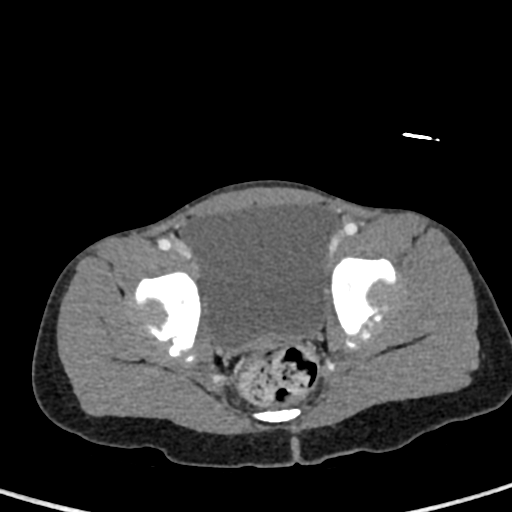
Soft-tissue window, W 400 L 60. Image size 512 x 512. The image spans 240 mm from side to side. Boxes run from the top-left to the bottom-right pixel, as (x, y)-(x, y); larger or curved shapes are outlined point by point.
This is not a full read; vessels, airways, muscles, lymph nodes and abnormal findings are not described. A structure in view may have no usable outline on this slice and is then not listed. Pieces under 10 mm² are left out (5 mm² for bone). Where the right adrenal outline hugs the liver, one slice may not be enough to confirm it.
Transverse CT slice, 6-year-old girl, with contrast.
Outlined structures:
Urinary bladder: outline (288, 201) (326, 204) (340, 221) (340, 229) (328, 245) (324, 324) (310, 335) (268, 336) (234, 350) (219, 351) (213, 344) (196, 260) (178, 229) (198, 214)
Rectum: outline (279, 341) (305, 341) (315, 348) (319, 359) (317, 385) (309, 397) (296, 405) (276, 409) (253, 407) (236, 393) (232, 370) (244, 354)
Skeleton: outline (175, 272) (186, 274) (195, 284) (200, 312) (191, 347) (181, 350) (176, 356) (172, 356) (169, 353) (169, 349) (173, 345) (172, 338) (160, 340) (151, 332) (149, 327) (154, 327) (160, 331) (162, 329) (168, 317) (163, 304) (155, 298) (146, 298) (139, 303) (136, 299) (136, 290) (145, 278) (156, 278); (255, 409)-(299, 421); outline (349, 257) (387, 260) (395, 273) (393, 282) (379, 278) (368, 288) (365, 298) (376, 311) (368, 317) (355, 334) (347, 333) (342, 327) (332, 294) (334, 269) (343, 259); (361, 330)-(369, 339); (375, 315)-(380, 320)
Outer skin contour: outline (256, 180) (297, 182) (365, 205) (410, 210) (450, 230) (471, 255) (501, 313) (510, 323) (510, 401) (485, 414) (437, 429) (392, 451) (357, 454) (271, 471) (221, 471) (186, 466) (146, 449) (99, 445) (54, 423) (36, 400) (32, 385) (32, 359) (46, 303) (64, 268) (80, 252) (102, 238) (149, 224) (218, 188)